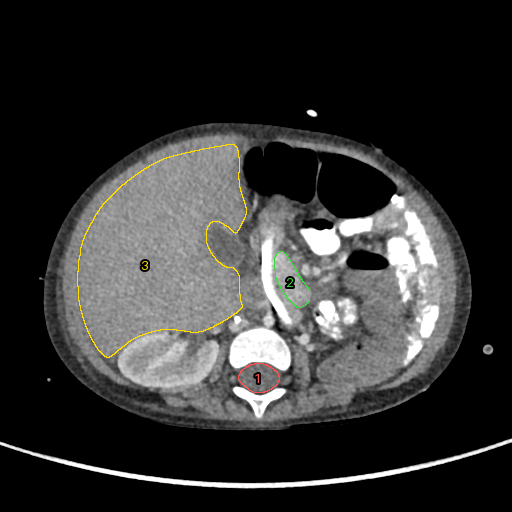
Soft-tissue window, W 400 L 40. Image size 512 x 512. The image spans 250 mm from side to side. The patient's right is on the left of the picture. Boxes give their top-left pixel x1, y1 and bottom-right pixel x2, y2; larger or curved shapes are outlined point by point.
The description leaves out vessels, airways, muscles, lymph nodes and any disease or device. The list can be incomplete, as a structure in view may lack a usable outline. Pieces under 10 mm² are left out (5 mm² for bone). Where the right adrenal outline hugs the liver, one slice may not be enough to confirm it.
CT, axial slice, 2-year-old boy, with contrast.
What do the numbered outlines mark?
1: vertebral canal
2: pancreas
3: liver
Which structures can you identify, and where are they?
[{"structure": "vertebral canal", "location": ["outline [254, 363, 263, 363, 276, 370, 279, 376, 277, 384, 271, 389, 264, 392, 253, 392, 245, 387, 239, 381, 238, 375, 243, 368]"]},
{"structure": "liver", "location": ["outline [226, 144, 234, 144, 238, 150, 238, 178, 246, 214, 235, 233, 218, 221, 211, 222, 206, 230, 206, 242, 219, 262, 237, 271, 242, 307, 203, 331, 152, 331, 132, 339, 111, 356, 104, 356, 85, 326, 77, 286, 80, 247, 95, 214, 122, 184, 149, 165, 169, 156]"]},
{"structure": "gallbladder", "location": ["outline [213, 224, 219, 224, 225, 227, 236, 238, 242, 253, 239, 262, 233, 265, 228, 265, 224, 263, 213, 251, 208, 239, 208, 232]"]},
{"structure": "pancreas", "location": ["outline [279, 251, 283, 251, 287, 255, 298, 274, 309, 289, 309, 301, 301, 307, 296, 307, 286, 297, 276, 280, 274, 257]"]},
{"structure": "duodenum", "location": ["outline [269, 210, 278, 210, 282, 216, 281, 243, 272, 256, 275, 282, 283, 297, 301, 313, 300, 320, 289, 328, 270, 307, 247, 306, 242, 297, 243, 282, 260, 275, 259, 255, 252, 248, 250, 239, 260, 223, 262, 214]"]},
{"structure": "small bowel", "location": ["outline [396, 194, 404, 195, 416, 208, 435, 251, 439, 275, 437, 323, 426, 344, 405, 367, 405, 308, 400, 298, 398, 277, 386, 251, 386, 242, 392, 233, 385, 236, 374, 233, 345, 236, 335, 252, 318, 255, 298, 229, 300, 220, 317, 216, 334, 221, 367, 218, 386, 208]", "outline [336, 296, 352, 297, 355, 299, 358, 306, 357, 321, 348, 329, 345, 337, 341, 339, 333, 339, 325, 335, 318, 328, 312, 316, 312, 310, 320, 300]"]},
{"structure": "large bowel", "location": ["outline [272, 140, 358, 158, 385, 172, 396, 183, 397, 190, 379, 211, 365, 217, 346, 219, 334, 219, 322, 209, 299, 206, 286, 199, 260, 197, 242, 182, 242, 158, 249, 147]", "outline [354, 248, 378, 252, 388, 259, 396, 275, 398, 297, 404, 311, 403, 351, 397, 372, 385, 381, 363, 387, 327, 383, 316, 372, 327, 358, 369, 334, 360, 312, 362, 298, 349, 293, 341, 282, 342, 268]"]},
{"structure": "right kidney", "location": ["outline [159, 332, 175, 332, 184, 336, 188, 342, 188, 352, 192, 352, 208, 340, 215, 340, 218, 344, 217, 356, 208, 374, 200, 381, 189, 385, 167, 387, 141, 385, 127, 378, 118, 366, 121, 352, 137, 339]"]},
{"structure": "bone", "location": ["outline [257, 328, 270, 330, 283, 341, 289, 352, 289, 364, 285, 369, 280, 369, 266, 361, 250, 361, 240, 367, 234, 367, 232, 365, 230, 362, 230, 349, 235, 339, 240, 334]", "outline [235, 387, 241, 387, 259, 396, 266, 394, 276, 388, 282, 388, 284, 392, 278, 398, 271, 400, 266, 405, 260, 416, 257, 416, 251, 404, 246, 399, 240, 397, 234, 392, 233, 389]"]},
{"structure": "body surface (skin)", "location": ["outline [208, 122, 251, 122, 302, 128, 369, 144, 412, 174, 435, 197, 451, 219, 465, 250, 471, 279, 471, 302, 465, 331, 455, 354, 426, 389, 398, 405, 349, 421, 255, 431, 200, 429, 159, 423, 129, 413, 89, 389, 64, 364, 48, 334, 42, 287, 48, 257, 66, 215, 96, 178, 139, 146, 174, 130]"]}]